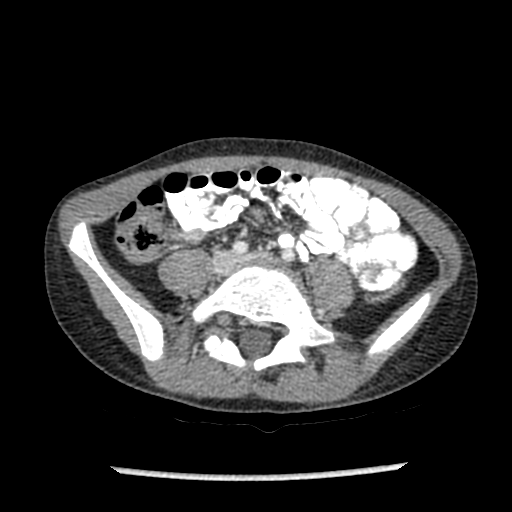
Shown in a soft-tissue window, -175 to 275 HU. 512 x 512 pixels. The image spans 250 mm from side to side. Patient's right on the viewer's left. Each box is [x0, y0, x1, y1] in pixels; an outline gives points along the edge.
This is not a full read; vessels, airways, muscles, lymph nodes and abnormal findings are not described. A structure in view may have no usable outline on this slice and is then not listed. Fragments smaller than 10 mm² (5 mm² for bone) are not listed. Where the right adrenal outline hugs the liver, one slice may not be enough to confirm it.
Transverse CT slice, boy, 6 years old, IV and oral contrast given.
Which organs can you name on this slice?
Small intestine and large intestine.
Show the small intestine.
Outline 266,164 343,178 378,197 413,233 417,245 413,265 389,288 371,291 364,288 353,273 336,259 321,255 309,262 300,261 289,247 278,245 259,233 199,227 185,229 164,194 163,176 168,173.
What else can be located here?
Large intestine: outline 156,180 160,182 163,198 173,220 180,229 186,232 186,236 181,244 151,261 136,263 117,248 114,241 114,224 120,210 147,185; [364, 278, 406, 302]
Bones: outline 82,222 85,224 89,242 96,259 108,277 160,324 163,345 162,353 158,358 150,360 142,354 138,337 124,309 97,273 70,249 69,244 73,229; outline 250,266 262,268 269,275 276,271 290,278 305,299 314,320 332,333 333,340 317,345 299,345 303,361 282,362 257,370 253,363 270,354 289,333 285,324 267,320 259,322 224,309 210,313 201,321 194,318 193,311 201,302 232,274 245,271; outline 211,335 217,336 221,342 223,342 225,339 232,342 237,348 239,355 244,361 243,365 235,366 233,364 229,364 225,361 219,360 211,356 205,348 204,344 204,342; outline 425,294 429,295 428,304 419,319 412,327 389,348 382,349 371,354 369,350 378,337
Skin surface: outline 215,137 289,139 325,146 389,174 443,210 464,235 477,277 473,316 453,354 426,376 384,397 348,407 292,414 222,413 192,407 132,388 104,373 82,355 56,320 46,290 44,243 55,208 69,192 92,180 181,144